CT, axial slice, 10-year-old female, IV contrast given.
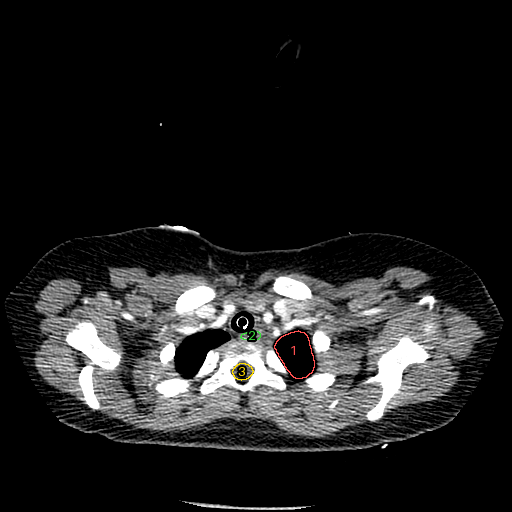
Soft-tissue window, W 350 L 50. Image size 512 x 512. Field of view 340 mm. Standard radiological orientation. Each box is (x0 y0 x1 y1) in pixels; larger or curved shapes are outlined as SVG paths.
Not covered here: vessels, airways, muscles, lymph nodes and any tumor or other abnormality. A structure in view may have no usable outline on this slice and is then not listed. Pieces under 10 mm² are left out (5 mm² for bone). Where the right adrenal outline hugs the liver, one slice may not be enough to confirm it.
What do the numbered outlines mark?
1: left lung
2: esophagus
3: spinal canal
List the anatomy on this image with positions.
Right lung: outline M207 330H222L227 333L229 337L226 341L209 349L205 354V357L197 372L192 377L187 378L176 368V350L189 336Z
Spinal canal: (232 363 253 380)
Esophagus: (240 331 260 340)
Left lung: (274 330 314 378)
Bones: outline M83 322H90L95 327L96 334L100 341L119 356V360L113 369L106 370L95 363L82 351L70 345L66 341L68 334L78 329L79 325Z; outline M86 366H90L92 368L91 380L94 391L93 392L99 405L96 408L91 407L86 402L84 399L81 386L79 384L80 372Z; (157 378 186 397); (160 344 175 363); (176 286 212 313); outline M210 351L217 353L218 355L215 367L210 372L199 375L200 369Z; outline M255 352L259 354V357L264 363L263 364L265 368L270 370L273 374L279 376L285 384V387L278 388L262 383H257L248 389H241L240 386L245 385L249 381L255 368L244 359H240L230 369V373L237 385L233 386L227 381L213 391L202 393L200 388L204 381L210 378L219 369V365L222 361L229 357L234 358L250 355Z; outline M268 351H273L284 368L283 371L275 370L267 363L266 354Z; (275 277 310 299); (308 373 333 391); (313 331 329 351); outline M403 337H408L420 346L427 354V357L422 362L408 364L402 370L401 384L397 392L386 403L382 414L378 418L372 420L369 419L367 414L379 402L383 388L380 381L368 380L378 373V363L380 359L394 348Z
Skin surface: outline M159 225L188 228L215 244L243 251L298 248L354 233L392 234L423 242L454 256L482 281L499 312L500 326L495 344L472 391L447 423L415 437L378 447L348 451H243L210 446L119 443L80 431L58 417L32 379L14 339L6 301L38 260L63 242Z